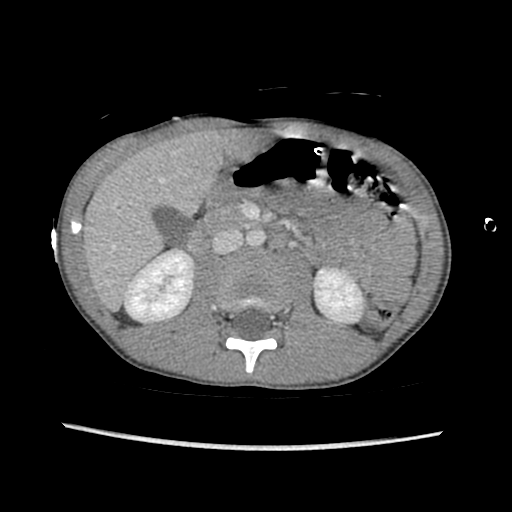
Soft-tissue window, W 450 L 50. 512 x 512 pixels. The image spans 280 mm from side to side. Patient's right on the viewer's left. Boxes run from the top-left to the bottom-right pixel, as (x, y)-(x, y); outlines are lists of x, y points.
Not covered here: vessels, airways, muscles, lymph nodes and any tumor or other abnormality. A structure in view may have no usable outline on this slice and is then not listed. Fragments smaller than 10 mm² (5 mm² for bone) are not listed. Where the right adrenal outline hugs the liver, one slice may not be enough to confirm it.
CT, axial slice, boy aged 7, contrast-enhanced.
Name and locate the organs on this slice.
[{"structure": "liver", "location": ["outline (226, 130) (275, 130) (278, 133) (225, 168) (191, 215) (170, 203) (160, 202) (152, 206) (150, 222) (162, 247) (131, 275) (118, 310) (110, 311) (94, 287) (85, 251) (85, 218) (96, 190) (117, 166) (150, 146) (177, 137)"]},
{"structure": "gallbladder", "location": ["outline (159, 207) (169, 207) (178, 210) (190, 220) (193, 227) (192, 233) (184, 242) (172, 243) (165, 239) (157, 231) (153, 222) (152, 215) (154, 210)"]},
{"structure": "stomach", "location": ["outline (290, 135) (310, 137) (318, 142) (323, 151) (325, 168) (321, 182) (315, 189) (305, 195) (276, 199) (243, 198) (224, 189) (223, 179) (233, 167) (275, 140)"]},
{"structure": "pancreas", "location": ["outline (221, 206) (238, 207) (246, 219) (246, 222) (239, 227) (230, 229) (214, 229) (208, 221) (208, 215) (211, 210)"]},
{"structure": "duodenum", "location": ["outline (203, 200) (207, 204) (206, 219) (211, 230) (211, 244) (203, 252) (193, 252) (188, 249) (187, 243) (196, 228) (193, 214)", "(269, 234)-(285, 249)"]},
{"structure": "small intestine", "location": ["outline (324, 184) (338, 198) (368, 206) (389, 223) (407, 215) (410, 217) (417, 240) (416, 261) (404, 304) (373, 295) (344, 267) (314, 264) (302, 250) (301, 246) (310, 244) (312, 237) (299, 219) (292, 213) (277, 211) (264, 203) (267, 200) (303, 198)"]},
{"structure": "large intestine", "location": ["outline (329, 144) (357, 150) (379, 162) (403, 190) (408, 201) (406, 212) (396, 219) (387, 219) (369, 204) (333, 192) (326, 182)", "outline (368, 297) (382, 300) (397, 305) (399, 307) (399, 310) (393, 320) (382, 331) (368, 331) (362, 326) (361, 323) (365, 317) (367, 307) (366, 298)"]},
{"structure": "right kidney", "location": ["outline (175, 248) (185, 251) (193, 260) (192, 288) (186, 305) (179, 313) (162, 321) (144, 323) (133, 319) (124, 307) (124, 297) (130, 281) (151, 260)"]},
{"structure": "left kidney", "location": ["outline (322, 267) (336, 267) (345, 270) (356, 281) (363, 299) (363, 313) (356, 323) (342, 324) (335, 322) (319, 310) (314, 298) (313, 282) (317, 270)"]},
{"structure": "skeleton", "location": ["(71, 221)-(81, 233)", "outline (229, 337) (238, 338) (246, 341) (257, 341) (273, 338) (276, 341) (276, 346) (273, 349) (261, 350) (255, 359) (253, 369) (250, 372) (248, 372) (246, 371) (246, 359) (243, 352) (239, 349) (230, 349) (226, 346) (225, 344)"]},
{"structure": "outer skin contour", "location": ["outline (195, 113) (235, 118) (296, 117) (329, 122) (389, 144) (424, 175) (437, 197) (449, 232) (449, 277) (430, 317) (374, 370) (345, 385) (316, 390) (217, 387) (191, 383) (145, 371) (127, 362) (77, 310) (60, 276) (52, 247) (54, 223) (70, 180) (91, 154) (111, 140) (171, 118)"]}]